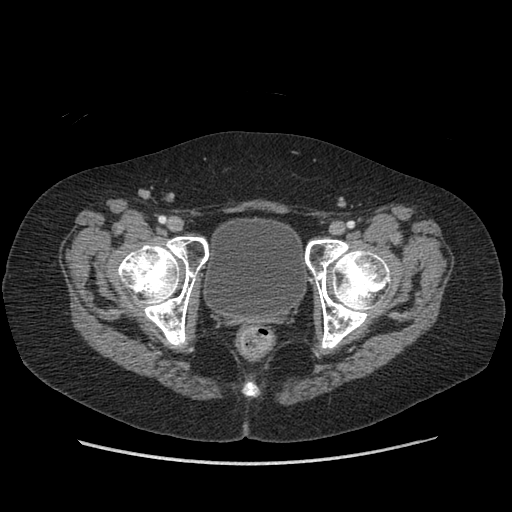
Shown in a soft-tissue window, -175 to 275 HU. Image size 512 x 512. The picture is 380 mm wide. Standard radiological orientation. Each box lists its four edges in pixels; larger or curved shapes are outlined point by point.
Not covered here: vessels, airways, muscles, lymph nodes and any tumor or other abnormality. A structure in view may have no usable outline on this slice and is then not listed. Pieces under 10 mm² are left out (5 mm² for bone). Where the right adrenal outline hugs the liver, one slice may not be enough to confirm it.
Transverse CT slice, 13-year-old girl, IV and oral contrast given.
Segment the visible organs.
[{"structure": "urinary bladder", "location": ["outline (240, 217) (279, 220) (297, 233) (303, 250) (306, 281) (301, 299) (291, 312) (229, 316) (214, 311) (205, 302) (203, 287) (212, 233) (223, 220)"]},
{"structure": "rectum", "location": ["left=235, top=323, right=276, bottom=361"]},
{"structure": "right femoral head", "location": ["outline (144, 246) (158, 246) (165, 249) (177, 263) (177, 286) (173, 293) (162, 301) (154, 303) (135, 301) (127, 295) (120, 283) (118, 276) (119, 265) (128, 254)"]},
{"structure": "left femoral head", "location": ["outline (360, 250) (378, 256) (387, 267) (390, 276) (389, 289) (385, 297) (378, 305) (367, 309) (354, 309) (345, 305) (337, 298) (334, 292) (333, 270) (335, 265) (345, 255)"]},
{"structure": "other bones", "location": ["outline (180, 236) (203, 238) (207, 244) (208, 257) (194, 275) (195, 279) (184, 318) (185, 339) (176, 345) (171, 343) (161, 328) (146, 315) (145, 309) (168, 298) (176, 298) (182, 291) (186, 265) (166, 245) (172, 239)", "left=245, top=383, right=255, bottom=395", "outline (322, 239) (339, 240) (348, 246) (342, 254) (331, 261) (325, 268) (328, 297) (336, 304) (341, 303) (352, 311) (359, 310) (366, 314) (365, 319) (357, 327) (332, 347) (322, 346) (324, 316) (320, 294) (316, 284) (316, 277) (305, 262) (305, 252) (308, 244) (313, 240)"]},
{"structure": "skin surface", "location": ["outline (220, 132) (271, 132) (321, 140) (439, 186) (469, 206) (491, 238) (503, 284) (503, 318) (491, 354) (482, 369) (366, 427) (294, 443) (264, 443) (251, 439) (213, 443) (151, 433) (91, 409) (38, 378) (20, 354) (1, 292) (1, 279) (10, 249) (29, 209) (49, 188) (78, 172) (124, 162)"]}]